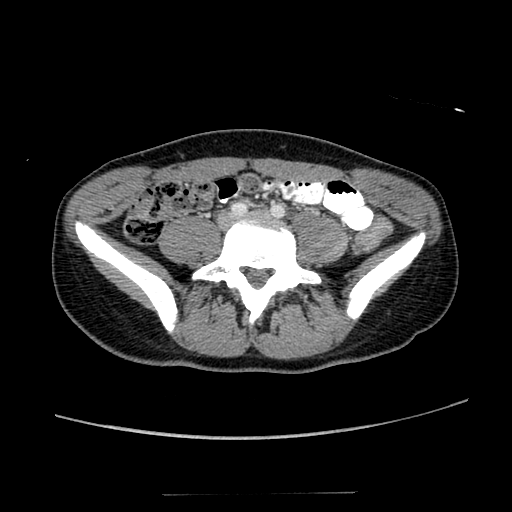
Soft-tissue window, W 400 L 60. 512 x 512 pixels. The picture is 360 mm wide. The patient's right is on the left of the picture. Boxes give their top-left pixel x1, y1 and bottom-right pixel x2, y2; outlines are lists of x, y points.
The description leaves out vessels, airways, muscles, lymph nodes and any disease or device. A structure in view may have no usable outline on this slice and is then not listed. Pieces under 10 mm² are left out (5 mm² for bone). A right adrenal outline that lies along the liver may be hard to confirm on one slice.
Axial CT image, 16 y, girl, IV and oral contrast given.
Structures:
Large bowel: outline [139, 195, 146, 197, 149, 203, 148, 215, 151, 218, 165, 219, 165, 224, 159, 238, 154, 243, 148, 245, 140, 245, 135, 243, 127, 239, 122, 232, 122, 224, 129, 205, 131, 201]; outline [375, 212, 381, 213, 386, 216, 392, 222, 393, 230, 374, 249, 367, 252, 357, 252, 354, 248, 353, 237, 356, 233, 364, 230, 373, 222]
Small bowel: outline [246, 173, 268, 180, 343, 180, 362, 194, 372, 214, 371, 221, 363, 228, 352, 229, 339, 213, 327, 209, 321, 202, 307, 205, 283, 199, 277, 190, 243, 194, 224, 203, 215, 197, 205, 211, 154, 216, 151, 214, 150, 199, 143, 189, 160, 179, 204, 182]
Bone: outline [77, 223, 93, 230, 115, 250, 157, 276, 166, 284, 173, 296, 177, 310, 171, 330, 165, 327, 150, 299, 134, 281, 109, 262, 96, 256, 80, 241, 76, 232]; outline [241, 220, 247, 224, 278, 232, 285, 229, 291, 233, 295, 240, 296, 263, 301, 268, 316, 273, 321, 280, 318, 283, 300, 282, 293, 287, 276, 290, 259, 316, 251, 322, 250, 311, 237, 287, 230, 287, 223, 279, 216, 282, 192, 277, 201, 267, 219, 257, 227, 231] with a hole [240, 266, 254, 267, 258, 271, 269, 267, 275, 273, 261, 288, 254, 289, 238, 269]; outline [422, 233, 425, 237, 423, 243, 412, 260, 405, 267, 399, 269, 388, 278, 372, 293, 367, 304, 357, 317, 353, 318, 350, 316, 347, 309, 351, 299, 350, 293, 354, 286, 378, 264, 412, 238]
Body surface (skin): outline [234, 128, 279, 130, 320, 138, 409, 170, 429, 181, 445, 203, 457, 249, 457, 286, 443, 316, 397, 350, 304, 373, 222, 372, 145, 365, 118, 357, 89, 338, 65, 312, 54, 288, 52, 243, 56, 214, 63, 197, 82, 178, 111, 160, 193, 134]